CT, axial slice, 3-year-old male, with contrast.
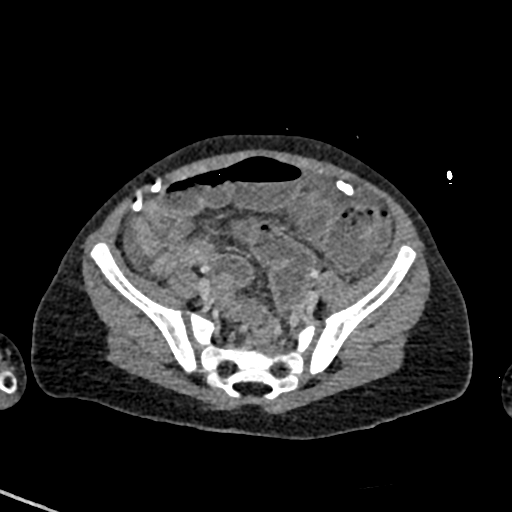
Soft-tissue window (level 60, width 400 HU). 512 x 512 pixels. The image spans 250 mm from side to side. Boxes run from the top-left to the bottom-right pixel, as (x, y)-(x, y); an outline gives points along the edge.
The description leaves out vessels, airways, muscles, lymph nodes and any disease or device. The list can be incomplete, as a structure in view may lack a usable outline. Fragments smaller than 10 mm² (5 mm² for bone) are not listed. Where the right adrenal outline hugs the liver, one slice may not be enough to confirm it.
On this slice:
[{"structure": "small intestine", "location": ["outline (153, 190) (159, 191) (159, 200) (147, 217) (147, 227) (151, 237) (159, 246) (172, 244) (182, 236) (186, 223) (192, 220) (194, 233) (207, 238) (218, 251) (203, 265) (184, 267) (164, 279) (155, 279) (140, 272) (131, 263) (123, 247) (125, 223) (137, 200)", "outline (307, 172) (333, 176) (357, 184) (371, 192) (380, 203) (373, 204) (354, 201) (343, 201) (337, 203) (334, 202) (322, 190) (314, 187) (310, 183)"]},
{"structure": "large intestine", "location": ["outline (251, 154) (273, 156) (295, 164) (304, 172) (308, 184) (333, 204) (355, 203) (386, 208) (391, 214) (390, 237) (371, 271) (365, 275) (352, 275) (340, 269) (325, 251) (299, 234) (285, 207) (259, 211) (233, 202) (220, 207) (203, 207) (185, 221) (174, 241) (162, 244) (153, 237) (149, 219) (160, 204) (161, 191) (167, 183)", "outline (223, 253) (241, 255) (253, 265) (252, 280) (246, 286) (236, 289) (234, 293) (238, 298) (249, 297) (255, 300) (276, 319) (277, 326) (273, 336) (266, 343) (249, 343) (246, 340) (248, 331) (246, 326) (240, 322) (230, 321) (214, 302) (208, 266) (214, 256)", "outline (249, 217) (269, 220) (311, 250) (317, 259) (309, 275) (309, 287) (285, 311) (279, 312) (275, 308) (268, 282) (268, 269) (256, 259) (246, 244) (234, 237) (230, 228) (231, 220)"]},
{"structure": "bones", "location": ["outline (98, 244) (104, 244) (107, 247) (123, 276) (140, 293) (157, 304) (179, 312) (195, 360) (193, 369) (188, 371) (182, 366) (153, 320) (107, 278) (91, 254)", "outline (193, 315) (212, 324) (213, 330) (209, 338) (211, 346) (219, 350) (255, 352) (271, 359) (272, 362) (267, 371) (278, 380) (291, 374) (292, 370) (283, 358) (298, 350) (300, 333) (306, 328) (312, 327) (311, 340) (300, 353) (302, 366) (296, 375) (296, 385) (292, 389) (270, 398) (268, 395) (272, 387) (259, 380) (236, 381) (232, 385) (236, 393) (234, 396) (223, 388) (212, 384) (208, 379) (210, 373) (202, 364) (202, 353) (206, 346) (197, 340) (193, 332) (191, 321) with a hole (221, 359) (233, 360) (240, 369) (224, 383) (214, 372) (215, 366)", "outline (404, 246) (409, 247) (415, 255) (394, 290) (349, 333) (330, 362) (322, 370) (312, 372) (310, 369) (312, 355) (328, 318) (367, 295) (385, 277) (400, 249)"]},
{"structure": "skin surface", "location": ["outline (226, 134) (289, 134) (326, 142) (376, 170) (411, 202) (425, 221) (465, 303) (473, 352) (471, 376) (465, 389) (440, 405) (367, 429) (318, 439) (278, 439) (203, 431) (137, 417) (90, 401) (57, 397) (33, 387) (1, 409) (1, 336) (20, 345) (28, 340) (40, 301) (82, 227) (121, 186) (151, 164) (183, 146)"]}]